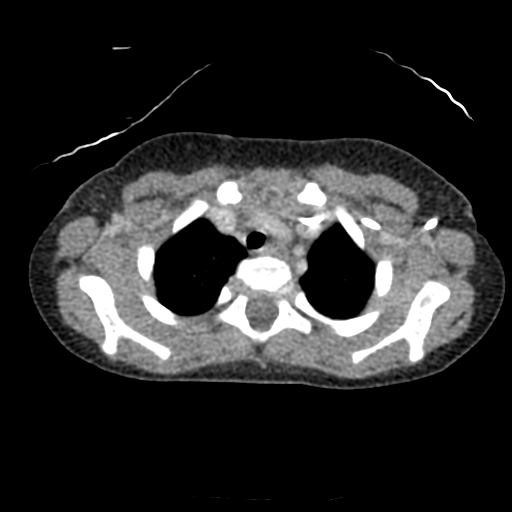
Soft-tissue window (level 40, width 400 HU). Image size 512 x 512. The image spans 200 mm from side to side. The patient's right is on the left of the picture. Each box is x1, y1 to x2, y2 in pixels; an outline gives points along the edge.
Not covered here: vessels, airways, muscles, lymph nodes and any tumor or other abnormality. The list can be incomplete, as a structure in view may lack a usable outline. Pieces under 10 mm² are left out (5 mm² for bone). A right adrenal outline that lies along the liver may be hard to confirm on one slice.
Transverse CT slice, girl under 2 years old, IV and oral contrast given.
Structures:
- Right lung: outline [198, 220, 205, 220, 220, 235, 234, 239, 245, 254, 235, 263, 233, 271, 207, 308, 195, 313, 178, 313, 166, 306, 159, 297, 155, 278, 156, 258, 163, 246]
- Vertebral canal: outline [260, 296, 272, 300, 276, 307, 274, 319, 267, 324, 254, 323, 249, 319, 247, 314, 248, 303, 253, 298]
- Esophagus: x1=263 y1=240 x2=281 y2=253
- Left lung: outline [334, 225, 339, 225, 373, 264, 373, 285, 365, 303, 354, 315, 344, 318, 332, 317, 317, 310, 308, 300, 300, 283, 308, 269, 310, 249, 318, 238]
- Bone: outline [83, 276, 96, 276, 101, 278, 111, 290, 114, 300, 113, 304, 118, 317, 134, 331, 167, 348, 170, 352, 169, 355, 163, 359, 144, 345, 123, 335, 117, 338, 115, 351, 113, 353, 106, 352, 102, 346, 106, 338, 104, 325, 96, 312, 91, 297, 79, 285, 80, 278]; x1=137 y1=246 x2=153 y2=279; x1=142 y1=295 x2=175 y2=324; x1=173 y1=200 x2=207 y2=231; x1=217 y1=182 x2=241 y2=204; x1=219 y1=287 x2=231 y2=303; outline [240, 295, 247, 298, 244, 313, 249, 326, 254, 331, 263, 333, 267, 332, 271, 328, 279, 314, 278, 304, 282, 300, 285, 300, 293, 310, 309, 322, 309, 331, 305, 332, 293, 327, 285, 327, 268, 336, 264, 340, 251, 337, 244, 333, 237, 326, 224, 321, 220, 317, 220, 314, 225, 311]; outline [265, 256, 282, 261, 287, 266, 290, 273, 290, 278, 275, 291, 269, 291, 266, 289, 254, 289, 237, 276, 239, 267, 243, 261]; outline [299, 293, 303, 294, 308, 304, 319, 315, 332, 321, 345, 321, 374, 311, 378, 312, 378, 314, 375, 320, 362, 331, 350, 336, 340, 335, 330, 324, 308, 314, 295, 304, 295, 298]; x1=297 y1=183 x2=326 y2=207; x1=336 y1=207 x2=364 y2=246; outline [430, 281, 445, 286, 449, 290, 449, 296, 437, 306, 432, 313, 430, 325, 423, 338, 421, 357, 414, 361, 410, 359, 410, 344, 402, 337, 377, 348, 357, 362, 354, 362, 352, 358, 354, 352, 373, 347, 404, 324, 415, 297, 424, 285]; x1=376 y1=260 x2=392 y2=296
- Body surface (skin): outline [174, 132, 275, 138, 362, 137, 380, 140, 409, 152, 460, 191, 499, 258, 507, 275, 508, 289, 495, 319, 483, 336, 446, 368, 412, 381, 372, 388, 149, 381, 112, 373, 84, 361, 54, 336, 36, 307, 29, 283, 32, 251, 50, 220, 82, 183, 139, 143]